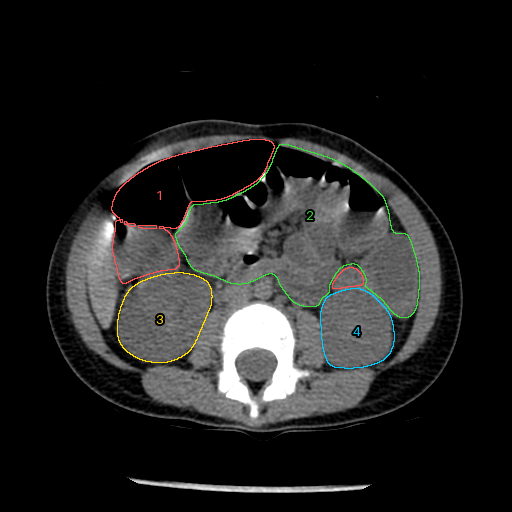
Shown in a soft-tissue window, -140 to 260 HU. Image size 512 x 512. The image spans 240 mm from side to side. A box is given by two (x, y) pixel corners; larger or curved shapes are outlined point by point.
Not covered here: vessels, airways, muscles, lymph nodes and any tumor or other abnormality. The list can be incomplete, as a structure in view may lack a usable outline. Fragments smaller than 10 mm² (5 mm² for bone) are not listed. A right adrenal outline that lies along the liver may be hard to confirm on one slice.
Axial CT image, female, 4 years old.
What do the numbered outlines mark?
1: large intestine
2: small intestine
3: right kidney
4: left kidney
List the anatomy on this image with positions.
- Liver: (87, 220)-(116, 328)
- Small intestine: outline (279, 144) (332, 158) (359, 174) (383, 196) (391, 228) (396, 233) (408, 235) (417, 261) (418, 298) (410, 316) (394, 314) (365, 286) (363, 272) (353, 263) (338, 270) (329, 285) (329, 292) (316, 306) (293, 302) (271, 273) (237, 284) (190, 266) (175, 237) (186, 221) (190, 207) (225, 200) (255, 184) (267, 171)
- Large intestine: outline (249, 139) (265, 139) (274, 145) (262, 175) (227, 197) (192, 201) (178, 227) (164, 228) (175, 242) (179, 265) (175, 269) (157, 271) (122, 283) (112, 252) (115, 221) (119, 218) (111, 206) (119, 188) (135, 174) (160, 160); (332, 267)-(363, 288)
- Right kidney: outline (174, 272) (194, 274) (206, 280) (211, 288) (210, 308) (195, 343) (187, 353) (167, 362) (139, 359) (122, 347) (117, 336) (118, 313) (124, 296) (142, 280)
- Left kidney: outline (350, 288) (369, 292) (386, 308) (393, 324) (393, 346) (390, 353) (377, 363) (353, 368) (334, 367) (327, 362) (323, 351) (320, 311) (327, 296)
- Bones: outline (258, 303) (275, 308) (285, 317) (294, 340) (292, 366) (307, 374) (297, 378) (293, 391) (285, 397) (265, 400) (264, 391) (272, 382) (277, 358) (273, 352) (262, 347) (242, 350) (236, 356) (234, 366) (239, 381) (247, 388) (249, 398) (257, 407) (257, 414) (253, 417) (249, 403) (227, 397) (219, 389) (219, 375) (223, 370) (222, 343) (226, 323) (238, 310)
- Skin surface: outline (194, 120) (227, 120) (257, 126) (298, 122) (331, 130) (354, 140) (392, 166) (429, 205) (455, 251) (463, 305) (453, 350) (443, 370) (418, 397) (382, 417) (340, 429) (242, 433) (123, 409) (95, 393) (72, 370) (54, 338) (46, 307) (48, 266) (58, 235) (98, 175) (133, 144) (164, 128)